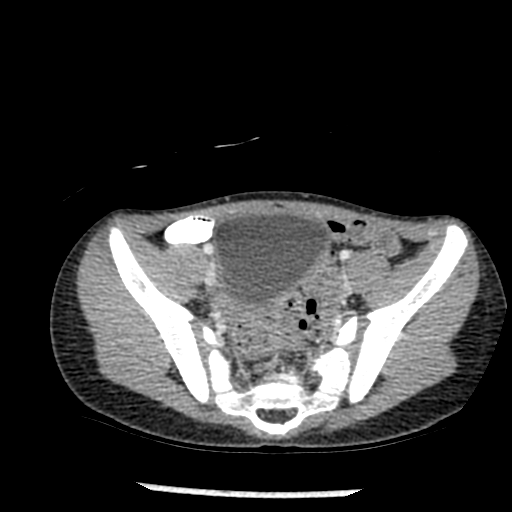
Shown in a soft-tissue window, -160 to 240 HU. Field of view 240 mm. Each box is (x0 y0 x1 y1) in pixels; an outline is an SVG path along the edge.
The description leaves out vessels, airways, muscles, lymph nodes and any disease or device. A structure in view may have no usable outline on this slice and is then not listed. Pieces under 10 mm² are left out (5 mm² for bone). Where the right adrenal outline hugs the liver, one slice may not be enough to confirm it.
Axial CT image, girl, 7 years old, with intravenous and oral contrast.
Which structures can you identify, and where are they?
- Small intestine: outline M197 214H204L213 219L211 234L208 238L195 243H176L169 242L166 240L164 234L168 226L178 220Z; about 2.5 cm² on this slice
- Large intestine: outline M328 254L332 255L339 268L340 286L333 298V312L319 333L309 339L298 353L253 358L234 355L225 341L223 306L228 304L250 311L267 310L293 291Z; outline M338 216H352L389 228L396 235L403 250L396 255H387L372 248L369 244L354 245L335 239L326 223V219Z; about 18.1 cm² on this slice
- Urinary bladder: outline M270 211L304 214L319 220L327 231L325 243L306 272L274 301L262 306L239 303L224 294L219 286L214 227L228 216Z; about 18.4 cm² on this slice
- Skeleton: outline M113 228L121 232L135 260L157 290L192 315L188 323L207 379L206 401H200L189 390L154 322L124 285L109 242Z; (203 326 219 344); outline M335 348L343 349L348 354L349 361L344 388L338 394H333L338 399L335 406L307 415L283 434H271L260 429L244 415L226 413L216 402L217 392L212 387L208 362L212 350H216L227 362L228 381L231 385L229 391L244 394L257 386L272 382L296 384L302 389L318 392L322 376L313 369L315 360Z with a hole M292 406L298 408V413L283 425L264 422L254 411L258 407Z; (335 316 356 345); outline M454 225L463 232L467 240L457 263L440 288L403 325L401 335L391 347L367 392L361 399L351 401L350 382L364 333L371 321L367 315L399 301L415 286L437 257L448 227Z
- Outer skin contour: outline M269 190L320 194L394 214L451 216L476 234L501 281L505 311L487 363L455 412L427 429L367 445L219 448L175 442L134 430L94 412L72 393L54 358L50 339V307L60 269L81 236L99 219L117 210L171 208L229 194Z